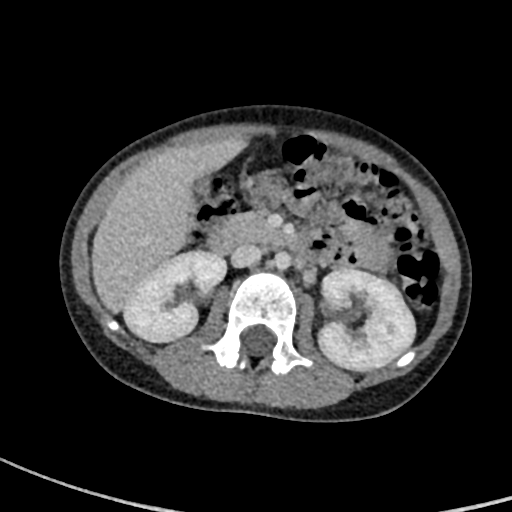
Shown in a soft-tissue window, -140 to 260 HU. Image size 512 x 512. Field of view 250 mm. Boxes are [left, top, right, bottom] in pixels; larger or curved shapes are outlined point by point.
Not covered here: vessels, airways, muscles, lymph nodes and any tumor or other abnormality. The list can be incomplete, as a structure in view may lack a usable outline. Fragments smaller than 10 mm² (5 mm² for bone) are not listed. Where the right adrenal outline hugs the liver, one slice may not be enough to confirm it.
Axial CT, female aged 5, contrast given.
Outlined structures:
Spinal canal: [243, 324, 275, 353]. Liver at outline 224,139 244,139 247,144 222,166 193,182 194,203 187,217 185,243 143,275 128,291 118,312 111,312 102,302 94,284 92,251 99,224 115,194 137,169 154,157 175,148. Gallbladder at [194, 178, 209, 193]. Pancreas at [220, 212, 276, 243]. Duodenum: [206, 229, 239, 254]; [273, 234, 308, 252]. The small intestine is at outline 264,175 283,176 291,185 314,184 327,200 339,200 353,188 384,192 399,187 421,216 428,233 428,243 419,246 414,231 405,223 396,223 390,231 395,247 391,273 357,266 333,267 327,262 312,261 304,252 311,236 321,233 324,227 291,213 283,206 268,209 255,202 248,194 247,185 251,178. Large intestine: outline 223,174 229,174 233,178 235,194 239,201 240,209 222,218 216,226 210,229 205,234 204,242 200,246 188,247 190,212 208,192 212,178; outline 297,133 309,134 333,149 359,160 373,162 395,173 399,181 387,189 349,183 334,196 325,194 312,181 298,182 293,179 290,166 280,156 281,143; outline 399,224 408,227 413,232 418,249 432,249 439,255 439,294 433,305 422,310 414,308 403,292 403,282 396,273 397,245 392,237 392,232 394,227. The right kidney is at outline 190,251 217,254 225,263 224,276 207,295 202,296 188,279 177,284 160,305 165,311 185,301 190,302 197,311 194,327 181,337 168,341 148,341 139,337 124,319 123,308 127,296 153,269 170,258. The left kidney is at outline 340,269 361,270 388,281 411,313 414,322 411,343 400,355 381,367 365,371 348,369 334,363 320,348 318,335 324,325 341,322 352,338 358,338 365,334 371,315 363,304 364,298 358,294 352,293 338,304 325,299 322,282 329,273. Skeleton: outline 260,273 279,277 292,293 295,316 291,344 302,358 311,362 310,365 296,364 285,373 275,373 271,366 275,359 273,349 277,336 264,323 248,325 239,333 238,358 233,367 220,365 215,352 207,347 216,344 224,336 230,307 238,288 250,276; [397, 352, 413, 365]. The outer skin contour is at outline 255,103 322,108 350,116 381,131 426,167 444,191 459,220 471,262 471,296 465,324 451,353 430,381 411,399 388,413 355,421 310,422 209,411 164,401 138,391 108,373 86,348 68,314 60,283 60,244 70,211 94,173 119,150 163,126 208,110.